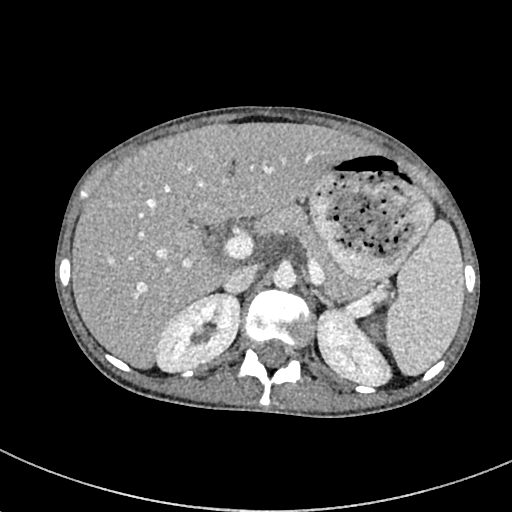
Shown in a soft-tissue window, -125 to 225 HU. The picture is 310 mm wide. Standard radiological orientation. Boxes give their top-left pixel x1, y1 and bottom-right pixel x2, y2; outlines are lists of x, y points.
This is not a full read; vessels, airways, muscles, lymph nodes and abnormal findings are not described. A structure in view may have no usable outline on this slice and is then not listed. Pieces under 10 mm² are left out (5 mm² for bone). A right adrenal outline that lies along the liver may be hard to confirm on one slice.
Transverse CT slice, girl, 15 years old, contrast given.
On this slice:
Spinal canal: outline [268, 346, 275, 346, 282, 351, 283, 360, 279, 365, 270, 366, 263, 361, 262, 353, 263, 350]
Liver: outline [226, 123, 294, 123, 323, 127, 373, 142, 385, 153, 358, 152, 335, 159, 317, 174, 295, 201, 212, 227, 207, 236, 231, 260, 231, 274, 212, 291, 188, 302, 161, 324, 153, 344, 153, 363, 147, 369, 139, 369, 103, 347, 80, 315, 74, 296, 72, 271, 78, 220, 100, 182, 134, 149, 184, 130]
Spleen: outline [438, 219, 451, 227, 461, 254, 464, 276, 461, 319, 444, 352, 419, 374, 407, 376, 400, 370, 388, 342, 371, 337, 369, 328, 372, 323, 379, 324, 383, 338, 386, 338, 387, 313, 399, 293, 398, 273]
Stomach: outline [370, 153, 382, 154, 400, 163, 424, 191, 435, 212, 429, 229, 394, 273, 375, 281, 353, 278, 339, 267, 310, 218, 307, 201, 310, 186, 327, 166, 349, 156]
Pancreas: outline [288, 206, 298, 206, 303, 210, 327, 253, 345, 275, 353, 280, 375, 285, 351, 301, 338, 303, 325, 293, 325, 273, 297, 236, 289, 232, 261, 237, 252, 233, 252, 228, 260, 217]
Duodenum: x1=210 y1=227 x2=225 y2=243
Left adrenal gland: x1=312 y1=289 x2=334 y2=307
Right kidney: outline [215, 294, 230, 294, 239, 303, 237, 332, 230, 345, 193, 368, 178, 372, 160, 369, 156, 361, 155, 345, 163, 325, 192, 302]
Left kidney: outline [329, 309, 346, 312, 378, 350, 391, 371, 391, 378, 387, 382, 378, 386, 356, 383, 341, 376, 326, 363, 318, 345, 317, 327, 321, 314]
Skeleton: x1=60 y1=260 x2=69 y2=284; x1=80 y1=191 x2=86 y2=196; x1=106 y1=355 x2=128 y2=370; x1=184 y1=372 x2=191 y2=375; outline [248, 350, 251, 350, 255, 353, 257, 356, 257, 360, 264, 367, 269, 380, 272, 379, 274, 374, 279, 369, 285, 368, 293, 360, 299, 363, 299, 378, 294, 382, 272, 382, 269, 387, 269, 402, 267, 404, 261, 403, 260, 401, 264, 394, 265, 388, 264, 384, 254, 375, 240, 374, 240, 369]; outline [268, 290, 282, 291, 297, 296, 304, 301, 308, 309, 307, 315, 301, 312, 290, 321, 280, 320, 274, 323, 278, 330, 285, 332, 293, 343, 287, 343, 275, 337, 259, 341, 247, 333, 246, 318, 250, 305, 258, 294]; x1=356 y1=386 x2=373 y2=393; x1=424 y1=362 x2=443 y2=379; x1=464 y1=266 x2=475 y2=290
Outer skin contour: outline [232, 106, 290, 106, 358, 120, 409, 148, 448, 188, 463, 215, 475, 248, 480, 276, 479, 301, 463, 352, 445, 378, 428, 393, 394, 409, 351, 417, 306, 417, 191, 407, 146, 397, 118, 385, 104, 375, 80, 348, 62, 311, 54, 276, 60, 228, 76, 184, 95, 161, 132, 136, 180, 116]